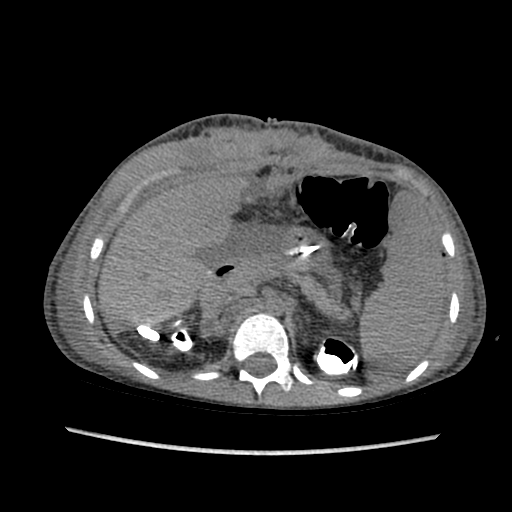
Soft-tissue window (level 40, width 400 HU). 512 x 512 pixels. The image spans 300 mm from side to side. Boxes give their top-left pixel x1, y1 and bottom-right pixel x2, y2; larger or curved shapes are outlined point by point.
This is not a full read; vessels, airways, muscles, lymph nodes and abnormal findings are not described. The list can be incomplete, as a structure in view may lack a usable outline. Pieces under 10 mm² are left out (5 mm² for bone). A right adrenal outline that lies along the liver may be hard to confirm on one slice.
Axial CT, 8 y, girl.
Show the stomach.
At x1=284 y1=228 x2=329 y2=266; 5.0 cm².
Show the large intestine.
At x1=167 y1=318 x2=193 y2=352; outline [309, 174, 337, 178, 373, 176, 385, 181, 390, 189, 390, 200, 387, 212, 388, 232, 382, 243, 371, 249, 357, 247, 347, 239, 332, 236, 314, 225, 298, 207, 294, 193, 296, 181]; x1=317 y1=336 x2=358 y2=374; 25.5 cm².
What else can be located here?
- Liver: outline [220, 176, 240, 177, 243, 182, 237, 204, 227, 212, 225, 233, 215, 243, 193, 252, 193, 256, 207, 267, 193, 302, 183, 311, 157, 323, 113, 332, 102, 316, 98, 292, 102, 263, 120, 226, 132, 212, 157, 194, 186, 182]; outline [299, 170, 302, 173, 298, 177, 277, 188, 271, 190, 268, 189, 269, 178, 271, 176, 275, 174, 292, 174]; 48.6 cm²
- Duodenum: outline [233, 261, 241, 262, 241, 267, 222, 283, 218, 295, 218, 313, 223, 333, 220, 335, 205, 335, 200, 330, 200, 297, 202, 289, 209, 277, 218, 267, 222, 264]; 5.1 cm²
- Pancreas: outline [253, 267, 276, 268, 281, 270, 283, 274, 245, 279, 238, 281, 228, 290, 223, 291, 226, 282, 236, 273]; outline [291, 272, 307, 276, 321, 285, 335, 299, 349, 308, 353, 315, 352, 319, 349, 321, 338, 321, 322, 311, 289, 278, 288, 275]; 6.2 cm²
- Spinal canal: x1=244 y1=353 x2=275 y2=376
- Small intestine: outline [328, 263, 331, 263, 335, 266, 341, 278, 344, 288, 344, 292, 341, 297, 337, 297, 331, 292, 326, 282, 314, 269, 314, 267, 316, 266, 323, 266]; 2.0 cm²
- Spleen: outline [400, 190, 417, 195, 437, 224, 446, 267, 443, 316, 430, 349, 403, 377, 371, 385, 367, 380, 361, 347, 360, 317, 366, 300, 382, 282, 390, 237, 390, 211]; 39.0 cm²
- Bones: x1=84 y1=297 x2=93 y2=321; x1=91 y1=239 x2=102 y2=257; x1=134 y1=363 x2=157 y2=378; x1=195 y1=372 x2=217 y2=380; outline [260, 314, 276, 320, 285, 334, 287, 342, 286, 357, 289, 363, 287, 375, 291, 380, 286, 390, 277, 381, 271, 380, 264, 385, 259, 393, 251, 381, 240, 379, 240, 372, 242, 370, 255, 378, 264, 378, 273, 373, 278, 367, 274, 356, 263, 348, 255, 350, 243, 359, 236, 357, 234, 340, 238, 330, 246, 320]; x1=294 y1=366 x2=311 y2=383; x1=338 y1=387 x2=360 y2=396; x1=407 y1=362 x2=427 y2=381; x1=442 y1=234 x2=453 y2=255; x1=450 y1=294 x2=458 y2=321
- Skin surface: outline [213, 114, 243, 114, 264, 121, 308, 122, 373, 142, 414, 162, 447, 195, 473, 247, 485, 291, 483, 334, 472, 357, 458, 373, 417, 391, 368, 405, 317, 411, 270, 411, 197, 403, 121, 385, 79, 367, 60, 350, 46, 323, 44, 287, 54, 255, 70, 227, 110, 173, 135, 150, 181, 124]